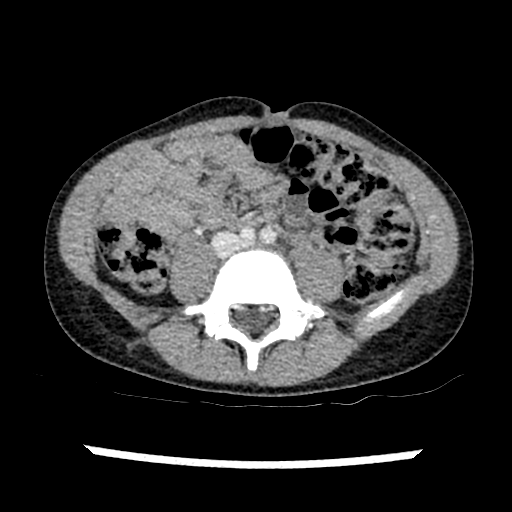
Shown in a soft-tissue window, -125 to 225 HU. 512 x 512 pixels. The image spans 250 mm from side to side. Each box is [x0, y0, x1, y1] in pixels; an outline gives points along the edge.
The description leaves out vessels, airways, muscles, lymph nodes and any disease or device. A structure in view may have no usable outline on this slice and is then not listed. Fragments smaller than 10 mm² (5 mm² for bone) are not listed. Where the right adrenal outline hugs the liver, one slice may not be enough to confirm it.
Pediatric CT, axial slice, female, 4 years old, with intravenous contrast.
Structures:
- Large intestine: outline 108,222 143,224 162,235 167,249 169,276 161,292 151,296 138,295 109,272 102,261 94,237 96,226; outline 305,133 348,146 370,158 393,180 415,219 417,238 406,274 386,294 367,303 355,305 342,297 343,278 357,254 360,225 347,203 332,189 318,182 316,153 302,137; about 32.9 cm² on this slice
- Small intestine: outline 266,124 286,124 298,132 314,153 315,180 340,198 353,214 358,238 355,253 347,265 329,249 317,247 294,261 287,243 269,225 218,229 208,234 202,245 183,249 171,256 166,238 149,224 130,220 98,223 102,203 115,183 148,150 183,136; about 53.3 cm² on this slice
- Skeleton: outline 251,250 263,250 280,257 300,298 323,312 319,317 312,314 303,331 294,339 281,338 261,347 254,370 248,368 246,349 239,342 210,336 206,332 204,314 185,311 189,306 208,300 221,268 233,255 with a hole 238,302 275,304 280,311 279,325 261,340 248,339 229,322 227,309; outline 398,292 401,292 401,297 392,305 393,306 389,311 384,313 383,312 374,317 371,317 369,315 372,311
- Outer skin contour: outline 225,96 250,98 275,109 305,102 342,106 363,116 411,149 446,181 459,200 469,224 473,278 463,322 437,355 411,371 360,387 300,397 241,397 179,387 114,367 88,354 67,335 48,299 43,262 48,218 63,185 83,162 114,140 193,104